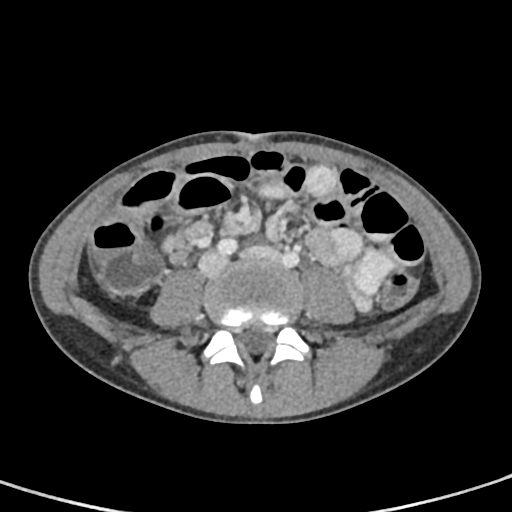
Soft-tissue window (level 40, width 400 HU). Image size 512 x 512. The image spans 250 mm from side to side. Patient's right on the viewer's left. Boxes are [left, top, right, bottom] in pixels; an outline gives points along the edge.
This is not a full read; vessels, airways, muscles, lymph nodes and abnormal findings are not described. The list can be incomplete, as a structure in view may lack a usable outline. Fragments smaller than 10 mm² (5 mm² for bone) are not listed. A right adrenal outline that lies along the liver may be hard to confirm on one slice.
Transverse CT slice, boy, 9 years old, contrast given.
Structures:
- Large intestine: outline 110,210 118,210 131,217 159,212 165,220 165,225 156,238 157,249 164,263 163,275 156,284 139,293 111,292 98,283 92,271 88,255 90,232 96,220; [381, 271, 418, 310]
- Small intestine: outline 260,149 281,151 290,161 349,166 376,181 400,203 416,224 425,244 423,259 415,266 391,269 376,292 374,308 361,313 354,309 348,289 337,272 319,260 303,242 304,236 316,226 307,212 306,207 313,198 307,191 296,197 269,199 258,195 244,181 230,180 228,186 233,198 194,217 159,209 133,215 115,205 118,196 134,179 151,170
- Skeleton: [204, 331, 242, 364]; [222, 309, 251, 326]; [250, 385, 261, 403]; [261, 312, 287, 324]; outline 287,327 291,328 298,335 308,347 308,350 306,352 300,353 303,357 303,359 301,360 283,359 273,364 271,362 276,352 276,347 278,345 276,340 277,337 279,333 284,328
- Outer skin contour: outline 211,131 306,132 326,136 383,158 424,187 465,231 480,266 477,302 453,344 425,370 382,395 331,415 294,423 226,423 185,415 121,391 72,361 51,339 32,302 29,265 40,236 63,208 113,168 164,143